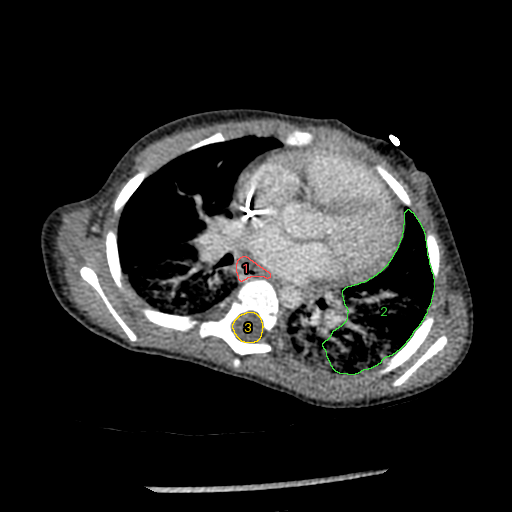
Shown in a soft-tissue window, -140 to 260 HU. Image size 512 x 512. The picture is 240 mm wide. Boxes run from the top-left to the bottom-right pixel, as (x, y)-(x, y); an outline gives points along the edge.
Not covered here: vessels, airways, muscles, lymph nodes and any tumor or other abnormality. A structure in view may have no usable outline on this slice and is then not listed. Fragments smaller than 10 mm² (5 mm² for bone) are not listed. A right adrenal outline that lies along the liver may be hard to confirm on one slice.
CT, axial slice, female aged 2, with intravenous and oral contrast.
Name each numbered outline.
1: esophagus
2: left lung
3: vertebral canal
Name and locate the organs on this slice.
| Label | Position |
|---|---|
| Right lung | outline (248, 133) (275, 136) (281, 146) (245, 173) (237, 189) (232, 214) (214, 220) (198, 241) (199, 251) (208, 261) (225, 254) (233, 257) (234, 289) (214, 308) (198, 315) (167, 313) (151, 307) (135, 294) (121, 270) (116, 223) (123, 206) (152, 171) (174, 156); area 37.1 cm² |
| Heart | outline (283, 148) (352, 156) (373, 170) (398, 201) (403, 215) (401, 242) (383, 268) (349, 285) (306, 286) (282, 277) (244, 249) (234, 230) (231, 215) (238, 182) (254, 161); area 41.5 cm² |
| Vertebral canal | (232, 312)-(263, 342) |
| Esophagus | (236, 256)-(270, 281); area 1.2 cm² |
| Left lung | outline (407, 209) (414, 213) (424, 230) (434, 278) (434, 291) (427, 313) (395, 353) (358, 373) (339, 373) (330, 365) (322, 343) (347, 318) (342, 290) (367, 280) (388, 263) (402, 236); area 20.4 cm² |
| Bone | outline (83, 267) (88, 267) (94, 271) (103, 294) (111, 305) (111, 307) (135, 335) (136, 338) (134, 340) (129, 338) (98, 292) (81, 276) (80, 270); (105, 233)-(120, 285); outline (142, 173) (144, 173) (140, 183) (121, 206) (116, 209) (114, 206) (115, 202) (124, 186) (132, 178); outline (148, 311) (156, 311) (169, 315) (181, 316) (186, 318) (186, 320) (189, 323) (194, 323) (191, 327) (185, 330) (168, 328) (151, 321) (146, 314) (146, 312); (193, 133)-(223, 147); outline (255, 280) (266, 281) (275, 292) (278, 301) (277, 311) (274, 314) (276, 317) (275, 322) (268, 329) (264, 326) (259, 314) (255, 310) (249, 309) (237, 315) (230, 324) (230, 330) (241, 342) (265, 344) (270, 349) (262, 353) (240, 354) (232, 349) (221, 337) (214, 335) (205, 335) (203, 337) (200, 334) (202, 324) (221, 321) (234, 302) (238, 304) (242, 303) (238, 295) (243, 286) (247, 282); (288, 132)-(311, 144); outline (378, 167) (386, 171) (403, 188) (408, 196) (408, 203) (402, 200) (392, 189) (378, 171); outline (429, 319) (432, 321) (429, 331) (416, 350) (400, 365) (388, 370) (387, 368) (392, 363) (394, 357) (407, 344) (414, 335) (414, 333) (423, 323); outline (442, 336) (446, 338) (446, 343) (443, 347) (423, 362) (401, 384) (395, 385) (395, 381) (402, 376); (427, 236)-(439, 273) |
| Body surface (skin) | outline (222, 109) (257, 109) (336, 120) (393, 142) (428, 177) (455, 240) (473, 311) (467, 352) (446, 378) (401, 401) (347, 409) (319, 407) (200, 365) (127, 349) (89, 330) (64, 309) (50, 286) (42, 257) (41, 235) (48, 217) (58, 208) (97, 190) (124, 154) (146, 134) (185, 116) |